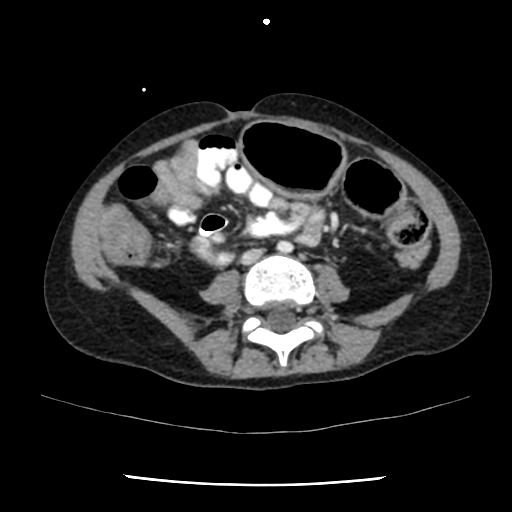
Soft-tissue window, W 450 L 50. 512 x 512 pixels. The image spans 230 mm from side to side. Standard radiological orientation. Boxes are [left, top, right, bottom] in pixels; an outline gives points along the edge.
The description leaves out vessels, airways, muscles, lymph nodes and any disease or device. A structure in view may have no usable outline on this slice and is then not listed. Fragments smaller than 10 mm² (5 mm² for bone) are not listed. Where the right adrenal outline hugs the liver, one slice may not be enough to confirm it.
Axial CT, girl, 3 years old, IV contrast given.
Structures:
- Liver: [99, 207, 113, 263]
- Large intestine: outline 118,202 127,207 153,235 152,251 147,263 149,264 154,258 162,258 169,263 166,267 151,267 148,264 145,266 122,266 116,263 107,234 107,209 110,204; outline 257,120 276,120 312,128 344,144 347,151 345,164 326,196 311,200 287,197 250,173 242,160 239,141 245,126; outline 356,156 370,158 395,173 407,193 429,215 431,249 419,268 408,270 399,266 395,258 398,249 386,239 384,224 362,215 345,200 341,187 342,177 347,165
- Small intestine: outline 208,132 229,134 235,139 242,166 258,183 284,199 318,203 325,207 318,246 300,245 291,238 283,237 241,237 244,216 262,215 266,210 224,191 207,199 198,210 197,221 182,228 175,227 161,208 149,211 120,198 116,182 124,167 166,158 181,141 197,139; outline 210,212 223,214 227,220 227,223 222,231 225,243 221,243 218,246 219,250 228,249 237,252 235,259 224,269 215,269 209,266 196,257 188,248 189,241 200,232 198,227 200,220 205,214
- Bones: outline 252,317 259,320 260,322 257,326 259,328 261,327 280,335 286,334 294,329 304,326 309,321 317,322 320,324 322,329 320,332 318,332 311,328 310,329 313,332 313,336 302,341 291,349 287,355 286,364 283,366 281,365 278,354 275,350 267,345 248,339 248,335 253,330 245,331 243,326 244,323; outline 272,257 295,260 310,273 315,293 309,302 298,303 293,299 286,298 282,300 267,300 260,305 254,305 247,299 245,294 246,276 253,266
- Skin surface: outline 286,93 329,100 358,114 425,163 461,198 481,231 491,268 489,299 475,328 463,340 443,351 402,359 357,377 267,390 188,385 149,371 92,357 72,346 57,330 49,315 44,277 58,224 78,188 97,164 135,128 168,109 194,102 245,109 271,96